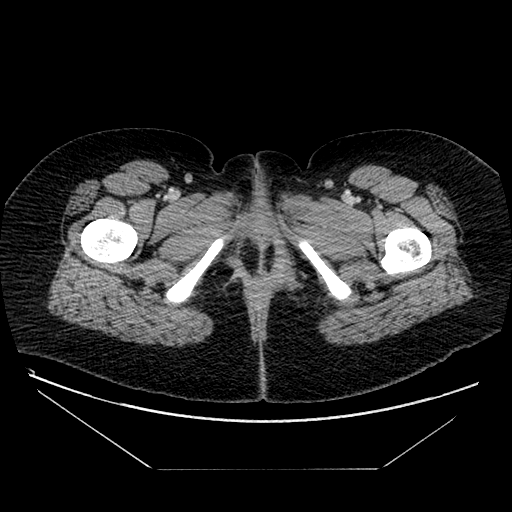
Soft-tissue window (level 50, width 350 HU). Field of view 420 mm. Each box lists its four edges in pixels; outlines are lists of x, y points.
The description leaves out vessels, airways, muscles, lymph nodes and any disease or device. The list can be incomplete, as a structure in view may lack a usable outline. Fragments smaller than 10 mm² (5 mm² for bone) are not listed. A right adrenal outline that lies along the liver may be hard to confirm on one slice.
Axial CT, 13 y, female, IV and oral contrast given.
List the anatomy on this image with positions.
Right proximal femur at left=81, top=219, right=136, bottom=262; 13.0 cm². The left proximal femur is at left=382, top=229, right=430, bottom=272; 11.6 cm². The other bones are at outline (217, 239) (221, 240) (222, 246) (197, 279) (189, 295) (185, 299) (178, 302) (169, 300) (166, 295) (169, 289) (195, 266) (203, 257) (210, 246); outline (304, 241) (311, 246) (319, 258) (333, 273) (347, 285) (350, 291) (347, 296) (340, 299) (330, 291) (322, 275) (300, 247) (300, 243). Skin surface at outline (116, 128) (160, 128) (186, 134) (203, 143) (219, 164) (239, 154) (263, 150) (281, 152) (302, 164) (322, 145) (337, 138) (392, 128) (429, 132) (459, 144) (493, 169) (509, 216) (510, 290) (499, 328) (488, 339) (454, 353) (415, 377) (372, 393) (326, 403) (187, 401) (133, 391) (65, 365) (25, 355) (14, 338) (1, 290) (1, 221) (8, 199) (28, 172) (59, 146) (80, 136).